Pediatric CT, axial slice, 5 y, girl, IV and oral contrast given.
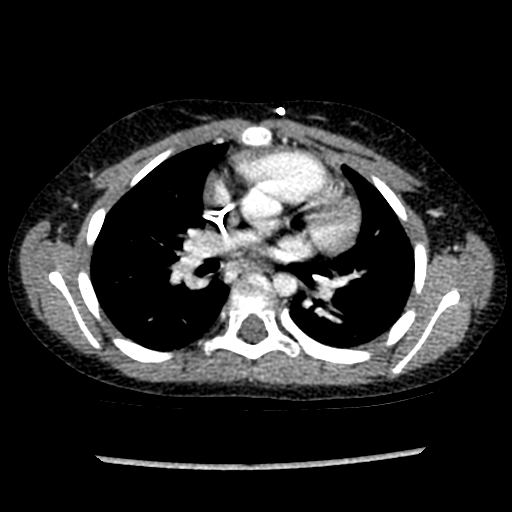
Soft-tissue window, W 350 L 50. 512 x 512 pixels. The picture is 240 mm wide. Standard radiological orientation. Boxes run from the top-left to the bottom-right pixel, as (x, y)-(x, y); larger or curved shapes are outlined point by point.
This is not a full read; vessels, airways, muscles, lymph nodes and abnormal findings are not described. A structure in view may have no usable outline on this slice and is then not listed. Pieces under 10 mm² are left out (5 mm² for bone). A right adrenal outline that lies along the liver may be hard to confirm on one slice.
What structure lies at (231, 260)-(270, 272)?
Esophagus.
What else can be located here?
- Spinal canal: (238, 316)-(266, 342)
- Right lung: outline (221, 144) (225, 150) (208, 168) (201, 184) (199, 216) (203, 223) (187, 225) (183, 231) (174, 233) (173, 237) (180, 242) (178, 247) (167, 245) (134, 224) (148, 238) (176, 256) (174, 261) (163, 267) (172, 302) (177, 300) (180, 287) (199, 296) (213, 282) (225, 287) (227, 294) (209, 326) (184, 345) (173, 343) (165, 349) (158, 343) (146, 344) (140, 336) (126, 334) (100, 302) (92, 281) (96, 241) (110, 211) (154, 169) (187, 150) with a hole (185, 299) (188, 303) (182, 314) (192, 329) (190, 333) (176, 318); (198, 259)-(218, 274)
- Left lung: outline (345, 168) (371, 185) (393, 212) (413, 254) (413, 275) (405, 301) (390, 323) (358, 345) (337, 347) (322, 343) (304, 332) (292, 319) (290, 305) (298, 301) (317, 315) (337, 322) (338, 315) (342, 313) (335, 300) (337, 291) (370, 277) (369, 267) (353, 263) (347, 271) (333, 265) (338, 257) (358, 243) (364, 222) (360, 196)
- Heart: outline (264, 146) (286, 147) (320, 157) (351, 184) (360, 202) (361, 221) (357, 237) (346, 251) (326, 261) (282, 262) (236, 251) (211, 236) (205, 217) (208, 176) (231, 156)
- Right breast: outline (191, 100) (220, 102) (227, 107) (228, 112) (223, 117) (157, 137) (91, 175) (76, 172) (76, 162) (81, 152) (116, 123) (157, 104)
- Left breast: outline (318, 100) (351, 106) (396, 124) (417, 141) (421, 154) (420, 162) (418, 164) (406, 163) (364, 141) (309, 119) (304, 115) (303, 110) (309, 103)
- Skeleton: outline (54, 271) (59, 273) (62, 277) (64, 284) (84, 325) (97, 342) (97, 347) (95, 347) (85, 335) (74, 315) (72, 307) (63, 293) (50, 281) (49, 274); outline (80, 274) (85, 274) (91, 284) (97, 301) (97, 316) (89, 310) (82, 297) (78, 282); (86, 210)-(104, 243); outline (118, 339) (129, 341) (148, 350) (164, 354) (167, 358) (159, 362) (139, 361) (123, 352) (116, 345) (115, 341); outline (165, 152) (169, 153) (163, 160) (137, 182) (134, 184) (132, 183) (132, 179) (140, 170) (154, 158); outline (235, 295) (244, 298) (259, 296) (265, 302) (261, 309) (273, 312) (273, 319) (277, 329) (282, 335) (296, 343) (299, 351) (293, 356) (283, 350) (276, 349) (267, 351) (256, 358) (249, 358) (222, 347) (217, 347) (207, 352) (205, 344) (217, 337) (224, 336) (228, 330) (230, 311) (238, 309) (234, 302) (237, 303) (239, 298) (235, 298) with a hole (251, 312) (256, 313) (264, 321) (268, 331) (268, 336) (255, 345) (246, 344) (235, 337) (241, 321); (242, 127)-(270, 144); outline (284, 310) (293, 323) (304, 334) (314, 341) (331, 348) (361, 351) (364, 352) (367, 357) (361, 361) (352, 363) (330, 362) (324, 359) (314, 357) (306, 352) (297, 338) (283, 325) (281, 314); outline (374, 178) (377, 178) (387, 186) (399, 200) (405, 211) (406, 216) (404, 218) (401, 217) (390, 205) (376, 186); (388, 312)-(414, 344); outline (452, 290) (455, 290) (459, 294) (459, 299) (457, 303) (448, 306) (439, 314) (433, 323) (429, 333) (419, 348) (398, 372) (394, 372) (394, 368) (414, 348) (420, 340) (443, 297); (415, 246)-(426, 291)
- Outer skin contour: outline (186, 98) (340, 102) (373, 112) (413, 136) (482, 210) (510, 271) (507, 303) (470, 358) (448, 377) (404, 393) (358, 400) (288, 402) (171, 398) (139, 393) (84, 375) (47, 349) (18, 313) (7, 280) (10, 248) (26, 210) (39, 191) (107, 126) (141, 108)